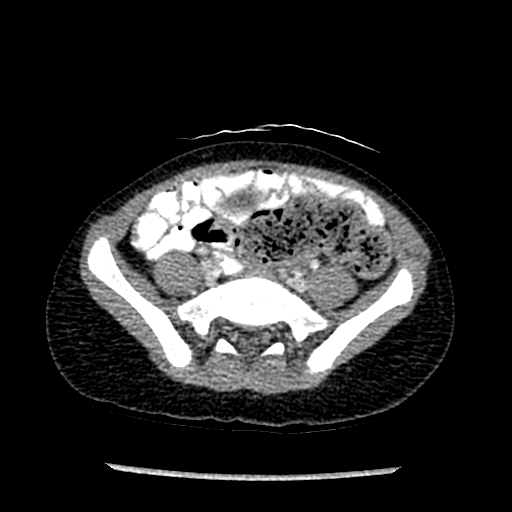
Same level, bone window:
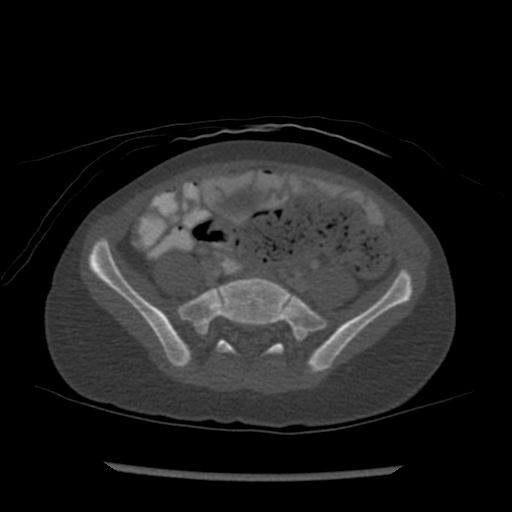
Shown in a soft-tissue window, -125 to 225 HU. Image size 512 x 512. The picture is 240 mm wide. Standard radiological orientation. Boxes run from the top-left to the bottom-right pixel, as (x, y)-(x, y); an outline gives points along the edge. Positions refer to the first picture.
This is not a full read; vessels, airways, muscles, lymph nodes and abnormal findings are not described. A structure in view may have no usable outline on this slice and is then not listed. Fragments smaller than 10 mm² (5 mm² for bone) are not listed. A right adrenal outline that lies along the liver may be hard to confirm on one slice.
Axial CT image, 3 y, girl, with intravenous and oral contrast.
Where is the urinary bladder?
At (224, 190)-(257, 215).
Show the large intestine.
Outline (315, 193) (338, 202) (355, 203) (369, 227) (382, 227) (390, 232) (393, 256) (382, 276) (363, 278) (314, 255) (280, 281) (240, 262) (233, 241) (252, 213) (278, 208) (293, 198).
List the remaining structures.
Small intestine: outline (260, 167) (361, 190) (379, 206) (384, 222) (372, 223) (357, 201) (340, 199) (322, 188) (295, 193) (278, 205) (264, 208) (257, 204) (259, 192) (256, 189) (238, 188) (220, 204) (227, 216) (239, 221) (229, 241) (230, 253) (243, 272) (238, 277) (225, 277) (215, 261) (183, 249) (173, 249) (151, 260) (132, 245) (132, 226) (156, 192) (175, 188) (194, 177) (204, 179) (214, 174)
Bones: outline (101, 238) (107, 241) (115, 264) (124, 279) (144, 299) (167, 316) (172, 327) (187, 346) (190, 351) (190, 359) (184, 366) (177, 367) (171, 363) (157, 336) (141, 314) (90, 269) (88, 256) (95, 242); outline (249, 277) (259, 277) (279, 284) (325, 320) (327, 325) (309, 331) (298, 341) (285, 320) (254, 325) (218, 315) (209, 322) (207, 332) (201, 334) (191, 321) (180, 317) (178, 307) (200, 294) (230, 281); (216, 339)-(234, 352); (266, 342)-(283, 353); outline (402, 269) (411, 277) (412, 294) (410, 299) (404, 303) (395, 305) (368, 323) (347, 343) (335, 357) (330, 367) (316, 372) (311, 371) (307, 362) (313, 352) (341, 324) (375, 303) (387, 291)
Skin surface: outline (240, 138) (295, 142) (339, 156) (392, 189) (434, 234) (452, 284) (455, 308) (453, 333) (435, 371) (399, 405) (368, 417) (315, 426) (274, 427) (183, 420) (131, 411) (90, 399) (72, 388) (56, 367) (46, 338) (46, 303) (60, 258) (84, 219) (105, 199) (163, 162) (204, 144)